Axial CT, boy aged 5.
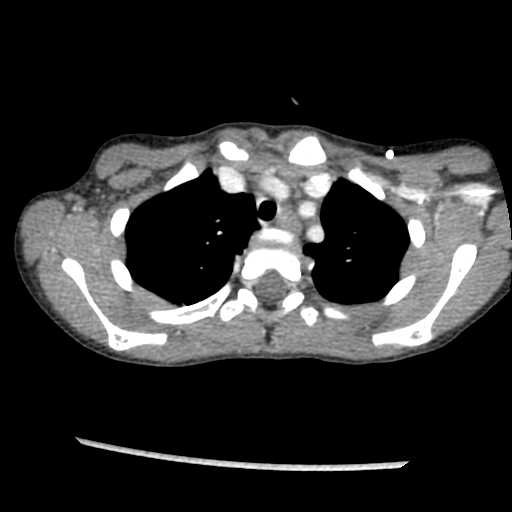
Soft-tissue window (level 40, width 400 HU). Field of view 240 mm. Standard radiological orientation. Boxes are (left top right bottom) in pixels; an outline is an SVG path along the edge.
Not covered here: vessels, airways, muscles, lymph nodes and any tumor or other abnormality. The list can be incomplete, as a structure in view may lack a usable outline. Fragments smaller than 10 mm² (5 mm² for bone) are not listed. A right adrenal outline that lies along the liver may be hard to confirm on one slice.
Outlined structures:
Spinal canal: (256 271 286 303). The right lung is at outline M206 168L213 171L228 192H245L253 196V216L259 229L235 258L231 275L220 289L195 303L173 305L149 293L133 280L124 260L123 234L132 210L140 202L156 192L169 190L197 177Z. Left lung: outline M339 179L359 186L390 207L402 219L407 230L409 241L399 263L397 279L382 297L373 301L340 303L323 296L312 276L315 261L304 252L307 244L324 239L321 208Z. Esophagus: (265 213 300 234). Bones: outline M66 258L75 260L81 266L88 293L100 311L113 325L131 332L165 334V341L162 344L144 343L126 349L113 348L109 344L107 330L98 315L76 282L61 266L62 262Z; (110 208 129 236); (111 260 131 290); outline M226 285L229 287V291L212 316H206L189 323L181 324L159 322L151 316V312L154 311L170 310L196 304L214 295Z; (164 163 197 189); (220 141 248 160); outline M243 288L249 290L255 297L257 304L254 310H252L248 305L244 304L243 308L239 313L228 320L222 319L220 316V310L222 307L230 301H235L238 298L239 290Z; (242 249 300 281); (282 291 303 312); (288 136 325 165); (301 308 317 325); (325 308 344 318); outline M356 168L359 169L368 178H371L373 181L380 185L384 194L383 198H378L349 177L348 174L350 171Z; outline M464 244L475 246L476 254L474 262L462 278L454 293L443 305L432 322L430 328L431 337L427 341L416 345L398 343H382L376 345L372 340L375 334L393 331L414 324L423 319L434 308L447 287L453 255L456 250Z; (385 275 415 304); (408 219 425 247). Skin surface: outline M231 122L307 125L376 144H405L444 138L466 139L479 144L493 163L510 208V292L445 345L420 355L383 363L231 359L158 367L111 359L78 343L41 309L19 273L14 239L24 208L40 194L66 186L78 178L98 150L113 138L132 133L188 134Z.